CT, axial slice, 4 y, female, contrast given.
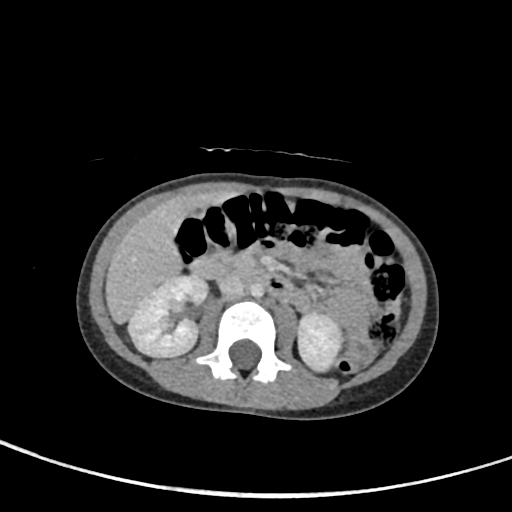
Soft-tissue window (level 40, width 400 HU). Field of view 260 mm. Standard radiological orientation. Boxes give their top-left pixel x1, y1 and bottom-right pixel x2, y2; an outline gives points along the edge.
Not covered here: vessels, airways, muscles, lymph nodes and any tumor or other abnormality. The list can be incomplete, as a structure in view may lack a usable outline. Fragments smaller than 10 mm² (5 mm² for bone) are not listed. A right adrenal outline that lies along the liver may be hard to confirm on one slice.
Structures:
The liver is at outline [209, 192, 235, 193, 223, 201, 196, 205, 190, 210, 172, 237, 179, 256, 179, 270, 148, 290, 123, 322, 116, 321, 106, 298, 106, 278, 113, 254, 126, 232, 165, 202]; 15.9 cm². Right kidney at outline [188, 275, 196, 276, 205, 283, 206, 298, 200, 304, 188, 300, 174, 301, 169, 306, 168, 313, 159, 319, 159, 329, 162, 334, 169, 335, 174, 332, 180, 321, 192, 319, 198, 327, 195, 343, 188, 351, 174, 357, 152, 357, 141, 352, 129, 332, 129, 323, 137, 306, 145, 296, 166, 280]; 10.2 cm². Large intestine at outline [258, 191, 316, 198, 364, 212, 391, 237, 395, 245, 405, 271, 405, 285, 401, 293, 387, 301, 375, 298, 359, 245, 344, 247, 327, 243, 307, 248, 282, 239, 261, 238, 243, 251, 222, 257, 199, 256, 187, 265, 182, 264, 174, 238, 188, 216, 201, 215, 208, 206]; x1=337 y1=356 x2=366 y2=374; x1=369 y1=311 x2=398 y2=347; 32.8 cm². The duodenum is at outline [202, 258, 215, 259, 239, 270, 256, 269, 278, 274, 290, 283, 292, 287, 292, 294, 288, 299, 282, 300, 276, 298, 264, 285, 260, 283, 246, 283, 240, 277, 222, 277, 212, 279, 202, 277, 194, 273, 190, 267, 194, 260]; 4.4 cm². Gallbladder: x1=195 y1=207 x2=202 y2=213. Pancreas at x1=223 y1=253 x2=255 y2=268. Small intestine at outline [265, 239, 286, 242, 307, 250, 325, 245, 345, 249, 359, 247, 374, 299, 383, 303, 401, 298, 400, 311, 383, 309, 369, 324, 368, 338, 381, 345, 381, 353, 369, 364, 364, 357, 342, 353, 341, 327, 331, 315, 319, 310, 299, 312, 292, 303, 295, 290, 304, 290, 316, 304, 326, 300, 344, 281, 327, 268, 301, 272, 296, 270, 293, 263, 271, 255, 260, 258, 265, 268, 257, 268, 257, 260, 247, 251, 256, 242]; 16.5 cm². Left kidney: x1=297 y1=312 x2=342 y2=371; 5.5 cm². Bones: outline [242, 302, 257, 304, 271, 317, 275, 331, 274, 355, 290, 367, 289, 369, 279, 369, 271, 381, 263, 382, 254, 379, 259, 373, 257, 366, 262, 351, 259, 345, 248, 337, 235, 340, 228, 348, 231, 362, 229, 370, 235, 376, 232, 378, 215, 377, 207, 363, 199, 363, 196, 360, 211, 354, 216, 349, 222, 316, 227, 309]. The skin surface is at outline [208, 172, 310, 177, 338, 182, 384, 205, 414, 233, 435, 273, 438, 323, 431, 352, 408, 386, 384, 403, 359, 413, 329, 419, 281, 419, 167, 403, 129, 388, 98, 363, 84, 341, 76, 310, 78, 279, 93, 239, 113, 213, 138, 194, 169, 180].